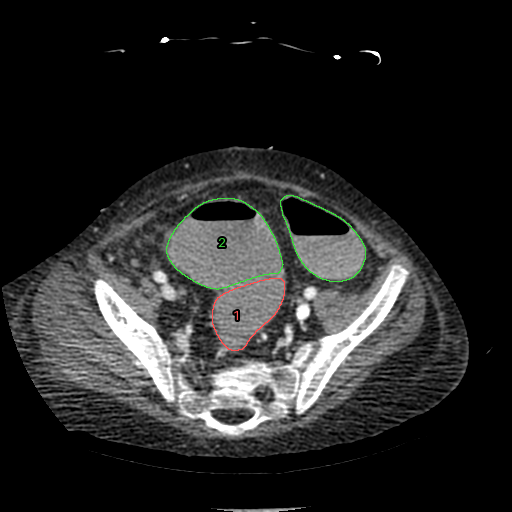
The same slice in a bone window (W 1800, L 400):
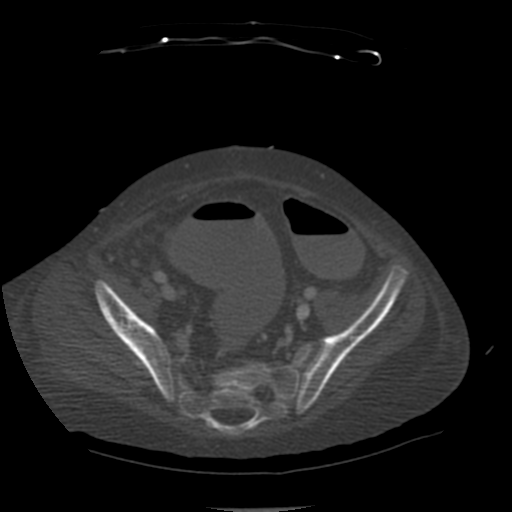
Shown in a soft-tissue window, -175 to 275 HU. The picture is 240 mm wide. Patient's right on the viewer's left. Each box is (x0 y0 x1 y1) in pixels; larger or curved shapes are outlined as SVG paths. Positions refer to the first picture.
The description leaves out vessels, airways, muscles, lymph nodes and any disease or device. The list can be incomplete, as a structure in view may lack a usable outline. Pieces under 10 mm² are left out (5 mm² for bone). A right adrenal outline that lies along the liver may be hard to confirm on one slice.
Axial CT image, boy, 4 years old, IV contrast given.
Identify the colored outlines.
1: rectum
2: large intestine
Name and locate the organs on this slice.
- Large intestine: outline M217 198L241 200L262 216L281 256L283 264L278 273L260 275L216 289L193 281L174 267L166 253L174 229L195 207Z; outline M286 195L297 196L335 214L356 232L365 247V259L353 277L342 281H329L316 276L304 266L295 251L282 215L280 200Z
- Rectum: outline M269 278H281L284 281V295L279 308L242 349H228L219 339L212 324V309L215 300L229 290Z
- Bones: outline M99 280L110 286L141 319L155 329L171 361L169 371L173 378L172 400H168L158 389L148 371L136 364L137 358L134 353L114 333L104 318L96 297V283Z; outline M394 266L403 268L407 273L389 311L347 354L317 398L303 411H298L294 399L284 416L265 419L239 433L220 431L207 425L200 417L179 412L176 402L181 392L210 396L221 388L216 384V376L253 364L277 360L292 366L301 382L302 375L320 351L321 340L343 331L363 313Z with a hole M265 385L275 394L274 400L268 404L254 395Z with a hole M244 406L255 413L238 424L221 423L211 415L219 407L234 409Z; (294 344 310 365)
- Skin surface: outline M236 146L282 150L329 168L395 220L424 253L453 298L468 339V359L463 375L436 405L365 439L312 451L256 458L193 457L107 441L68 426L53 411L20 354L2 302V290L64 246L121 193L150 172L191 154Z